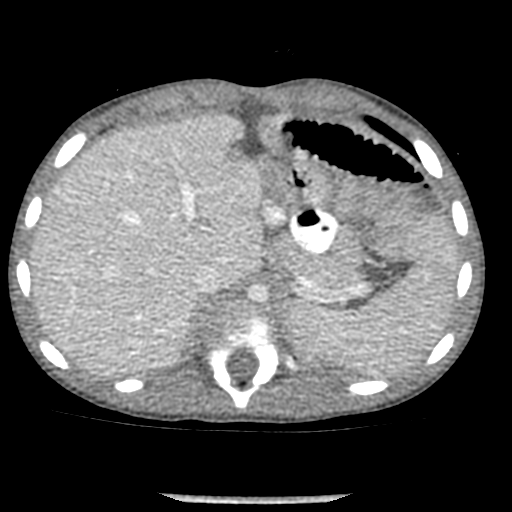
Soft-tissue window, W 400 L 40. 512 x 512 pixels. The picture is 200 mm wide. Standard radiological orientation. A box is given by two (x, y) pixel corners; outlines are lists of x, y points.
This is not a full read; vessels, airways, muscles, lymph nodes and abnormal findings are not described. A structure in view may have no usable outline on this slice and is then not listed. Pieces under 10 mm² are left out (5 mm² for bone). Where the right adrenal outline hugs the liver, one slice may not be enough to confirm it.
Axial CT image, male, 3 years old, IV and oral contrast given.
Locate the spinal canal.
Outline (239, 348) (251, 350) (255, 355) (258, 364) (255, 374) (251, 378) (244, 381) (232, 378) (226, 369) (226, 362) (229, 355) (234, 350).
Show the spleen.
Outline (443, 214) (453, 226) (459, 248) (453, 308) (440, 337) (412, 370) (393, 378) (371, 377) (314, 364) (294, 352) (282, 323) (280, 303) (283, 298) (299, 298) (336, 311) (364, 305) (408, 271) (414, 263) (406, 252) (410, 240) (427, 221); about 22.4 cm² on this slice.
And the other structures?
- Liver: outline (209, 113) (230, 114) (245, 126) (244, 135) (235, 144) (235, 149) (254, 161) (262, 188) (260, 214) (265, 239) (261, 257) (253, 269) (222, 289) (197, 293) (191, 307) (184, 347) (175, 363) (152, 374) (122, 379) (105, 380) (87, 375) (49, 340) (36, 309) (30, 257) (46, 198) (67, 166) (101, 138) (131, 126); about 69.7 cm² on this slice
- Right adrenal gland: outline (201, 293) (206, 294) (207, 299) (198, 317) (191, 342) (187, 347) (185, 343) (192, 320) (192, 311) (198, 296)
- Small intestine: outline (282, 111) (325, 113) (357, 124) (408, 156) (435, 187) (445, 211) (427, 218) (413, 233) (404, 251) (410, 263) (395, 277) (377, 281) (328, 255) (341, 228) (333, 207) (338, 194) (334, 177) (317, 163) (274, 151) (256, 139) (260, 116); about 23.5 cm² on this slice
- Stomach: outline (262, 153) (284, 160) (306, 162) (320, 168) (334, 184) (335, 195) (333, 199) (327, 203) (311, 205) (288, 204) (277, 200) (266, 190) (260, 176) (257, 157); about 4.5 cm² on this slice
- Large intestine: outline (265, 198) (269, 198) (286, 207) (319, 206) (328, 210) (339, 223) (337, 233) (328, 249) (320, 254) (307, 251) (293, 239) (286, 224) (269, 230) (262, 215) (262, 201); about 4.0 cm² on this slice
- Pancreas: outline (279, 229) (285, 229) (293, 242) (304, 252) (340, 263) (357, 274) (361, 280) (349, 287) (334, 289) (315, 283) (293, 271) (284, 264) (274, 247) (272, 237); about 3.5 cm² on this slice
- Left lung: outline (369, 119) (373, 119) (392, 130) (410, 146) (411, 150) (407, 149) (403, 145) (401, 145) (378, 130) (372, 125)
- Skeleton: (16, 260)-(30, 295); (25, 197)-(41, 227); (40, 341)-(67, 368); (55, 134)-(85, 167); (115, 379)-(142, 392); outline (253, 319) (258, 319) (267, 326) (266, 339) (276, 351) (277, 364) (275, 371) (269, 379) (261, 383) (252, 392) (245, 406) (238, 407) (231, 395) (214, 377) (214, 370) (210, 362) (214, 351) (228, 350) (229, 352) (224, 361) (224, 366) (230, 379) (229, 385) (239, 392) (244, 392) (252, 388) (254, 386) (252, 380) (259, 367) (259, 359) (254, 351) (255, 348) (248, 345) (247, 341) (233, 345) (234, 341) (228, 337) (236, 334) (248, 334) (251, 331) (252, 325) (250, 320); (349, 380)-(387, 395); (414, 140)-(441, 177); (427, 334)-(453, 363); (452, 201)-(467, 235); (457, 262)-(471, 297)
- Outer skin contour: outline (195, 78) (250, 85) (305, 78) (342, 82) (396, 106) (419, 123) (443, 149) (463, 183) (477, 221) (484, 253) (484, 289) (479, 315) (467, 344) (445, 373) (424, 391) (387, 409) (309, 424) (160, 422) (121, 415) (83, 400) (51, 378) (33, 358) (14, 319) (7, 267) (18, 210) (36, 168) (59, 136) (92, 108) (143, 88)